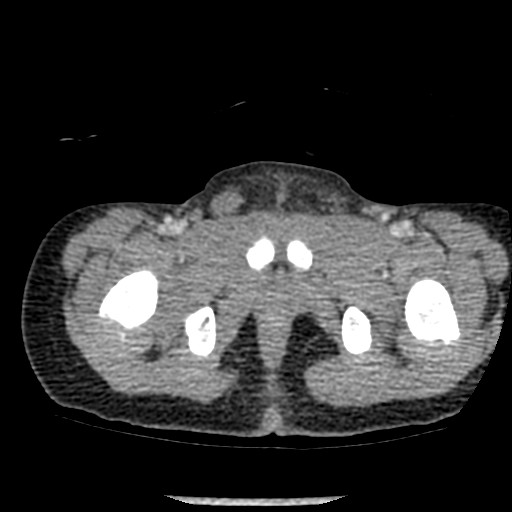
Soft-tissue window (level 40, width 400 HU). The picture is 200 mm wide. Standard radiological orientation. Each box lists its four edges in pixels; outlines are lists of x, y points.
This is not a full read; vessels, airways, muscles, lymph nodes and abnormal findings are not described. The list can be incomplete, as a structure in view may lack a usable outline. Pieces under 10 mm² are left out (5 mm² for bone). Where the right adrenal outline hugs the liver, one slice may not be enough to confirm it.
Pediatric CT, axial slice, male, 3 years old, with intravenous and oral contrast.
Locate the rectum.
At left=253, top=302, right=294, bottom=367.
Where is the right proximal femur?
Outline (137, 270) (148, 270) (157, 278) (157, 305) (153, 314) (144, 322) (132, 328) (124, 327) (100, 316) (100, 306) (113, 285) (127, 274).
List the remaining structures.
Left proximal femur: outline (424, 279) (438, 282) (449, 295) (459, 330) (459, 335) (453, 341) (447, 343) (421, 341) (410, 332) (407, 326) (404, 311) (406, 296) (415, 282)
Other bones: left=185, top=307, right=215, bottom=356; left=246, top=238, right=274, bottom=269; left=287, top=240, right=312, bottom=268; left=342, top=306, right=371, bottom=353
Skin surface: outline (257, 161) (314, 165) (337, 174) (363, 194) (383, 202) (476, 202) (495, 206) (510, 214) (511, 272) (507, 299) (510, 308) (477, 383) (456, 411) (427, 425) (354, 437) (242, 439) (152, 430) (108, 421) (65, 407) (45, 391) (26, 354) (21, 307) (30, 265) (49, 229) (68, 213) (93, 204) (179, 200) (218, 173)